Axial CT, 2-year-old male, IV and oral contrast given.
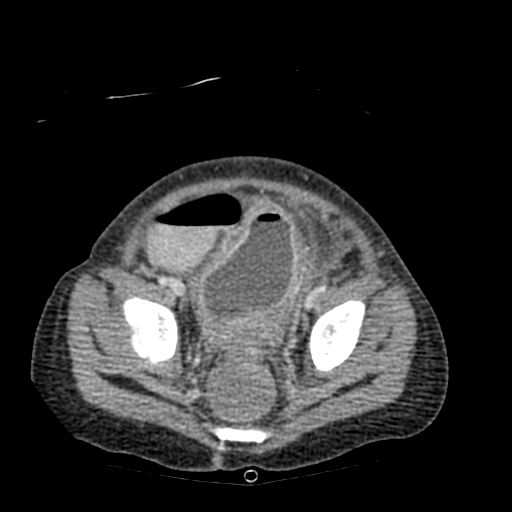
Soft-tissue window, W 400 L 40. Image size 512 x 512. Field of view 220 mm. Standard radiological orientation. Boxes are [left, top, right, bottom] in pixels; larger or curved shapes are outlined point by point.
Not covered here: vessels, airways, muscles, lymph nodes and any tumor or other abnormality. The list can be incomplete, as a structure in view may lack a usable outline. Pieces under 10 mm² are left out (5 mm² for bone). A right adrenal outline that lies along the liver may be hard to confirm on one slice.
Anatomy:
| Label | Position |
|---|---|
| Small intestine | [328, 222, 355, 251]; 1.1 cm² |
| Large intestine | outline 213,190 229,190 242,198 244,205 241,220 221,233 205,259 191,274 173,276 152,267 147,256 146,240 146,227 150,220 173,204; 10.4 cm² |
| Urinary bladder | outline 266,201 273,201 281,207 293,231 296,267 289,290 275,309 258,318 231,326 210,325 204,321 198,308 200,277 234,243 242,229 245,212 252,205; 15.6 cm² |
| Rectum | outline 236,342 250,344 260,352 276,391 275,402 270,410 263,417 249,422 220,419 212,409 205,390 206,381 218,354 226,345; 8.2 cm² |
| Bones | outline 134,297 159,304 168,309 173,315 177,339 174,352 167,359 153,363 148,357 140,356 134,349 132,344 134,330 127,321 124,312 125,302; [216, 428, 266, 442]; outline 350,300 359,301 364,306 354,347 342,362 329,370 320,370 316,367 311,356 310,337 312,330 325,313 |
| Skin surface | outline 240,155 285,159 326,176 370,213 394,245 437,317 447,353 448,380 442,405 433,420 419,432 373,443 330,461 297,470 194,473 107,451 82,440 61,421 43,397 32,374 31,354 40,315 58,281 87,254 120,210 150,184 194,162 |